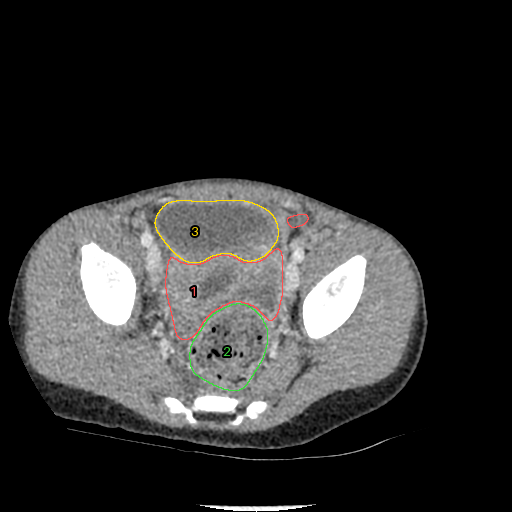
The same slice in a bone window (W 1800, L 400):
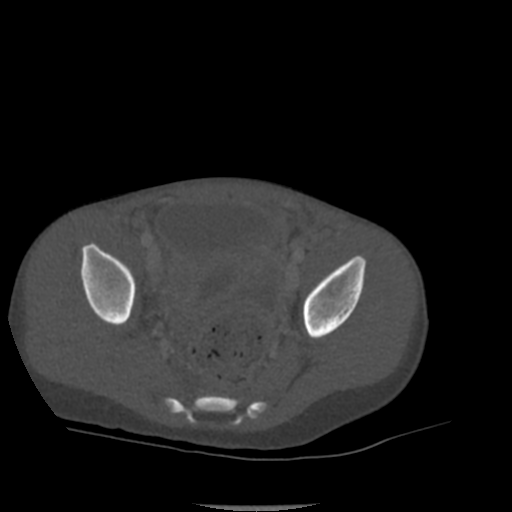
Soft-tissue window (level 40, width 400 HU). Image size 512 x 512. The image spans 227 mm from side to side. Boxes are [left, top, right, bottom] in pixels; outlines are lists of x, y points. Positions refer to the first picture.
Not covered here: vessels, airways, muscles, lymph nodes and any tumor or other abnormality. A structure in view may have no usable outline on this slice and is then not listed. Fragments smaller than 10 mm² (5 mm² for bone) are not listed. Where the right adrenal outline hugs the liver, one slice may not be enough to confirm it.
Axial CT, 4 y, male, IV contrast given.
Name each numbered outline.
1: small intestine
2: rectum
3: urinary bladder
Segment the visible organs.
The urinary bladder is at outline 176,200 252,202 268,210 275,218 277,240 264,256 251,261 230,253 213,255 200,262 185,261 164,242 154,223 162,206. Small intestine: outline 276,248 282,255 282,296 272,320 252,305 233,301 213,311 192,337 181,339 176,335 165,288 170,257 187,264 199,264 218,255 256,262; [287, 214, 308, 227]. The rectum is at outline 236,303 251,307 261,316 267,328 267,344 263,358 247,384 239,390 228,390 196,375 190,366 189,352 192,341 206,320 216,311. Bones: outline 92,242 125,264 134,278 136,286 134,303 130,316 122,324 114,325 102,320 95,314 86,299 80,276 81,248; [165, 397, 195, 423]; [193, 395, 238, 411]; [227, 416, 241, 425]; [246, 401, 266, 418]; outline 356,255 362,256 366,261 363,288 356,306 349,317 336,329 320,338 310,337 305,330 302,315 306,296 325,276. Skin surface at outline 204,178 241,178 284,186 372,222 402,244 413,259 422,281 427,323 418,363 395,396 377,409 316,439 275,450 217,448 81,423 64,417 48,403 24,362 10,319 16,278 32,244 57,219 87,204 155,186.